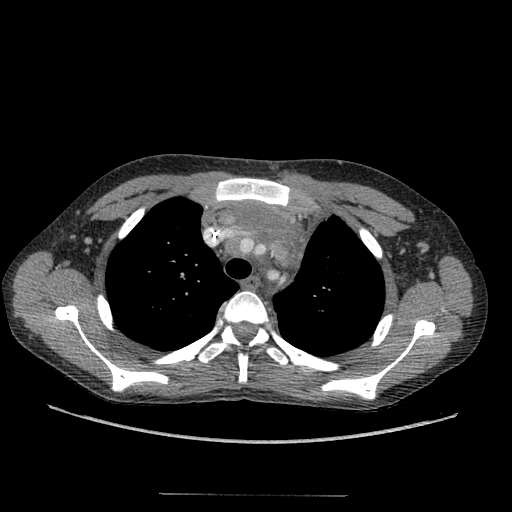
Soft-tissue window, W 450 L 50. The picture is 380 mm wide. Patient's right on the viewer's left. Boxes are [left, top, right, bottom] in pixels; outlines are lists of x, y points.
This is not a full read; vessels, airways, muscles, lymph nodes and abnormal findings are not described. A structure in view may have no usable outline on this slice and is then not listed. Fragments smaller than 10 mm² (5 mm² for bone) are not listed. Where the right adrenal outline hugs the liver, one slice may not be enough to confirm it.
Axial CT, 15-year-old boy, with intravenous and oral contrast.
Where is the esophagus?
Outline 250,276 255,276 259,279 259,286 254,290 243,290 240,286 240,282.
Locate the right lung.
Outline 171,198 184,198 200,206 201,239 215,255 221,274 233,281 237,289 221,302 212,327 204,335 176,349 159,349 129,337 116,324 106,290 106,269 114,249 156,205 with a hole 181,271 186,275 184,280 179,277.
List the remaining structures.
Spinal canal: outline 243,321 249,322 254,328 254,336 246,342 240,341 235,336 234,333 236,325
Left lung: outline 333,216 355,235 377,263 383,277 383,308 375,328 362,343 338,353 317,355 293,345 282,336 274,297 295,280 312,235
Bones: outline 68,305 72,305 77,309 77,319 81,331 86,339 103,357 115,366 122,369 138,372 155,372 161,374 167,378 167,383 157,381 141,381 134,382 121,390 114,390 112,388 113,377 111,370 105,362 87,345 75,324 70,320 59,320 55,316 55,310 58,307 64,307; outline 99,296 102,296 108,304 111,315 111,329 104,324 99,315 97,308 97,299; outline 139,209 143,209 143,214 140,219 123,237 119,237 119,231 126,220; outline 215,328 217,328 215,333 191,359 184,359 175,363 156,363 157,360 164,356 199,340 209,334; outline 227,326 231,328 232,333 239,344 230,343 227,348 223,349 214,356 211,363 206,365 199,359 200,354 210,345 222,341 222,333; outline 235,178 266,180 286,186 289,189 288,201 285,205 282,205 267,203 251,198 239,200 218,200 216,198 218,184 220,182; outline 242,292 251,292 260,300 266,313 266,321 254,323 243,319 234,322 228,320 224,316 225,308 228,303 237,294; outline 240,354 247,356 247,376 245,381 239,380 240,367 238,362 238,356; outline 260,328 263,329 268,335 267,339 262,343 255,343 253,345 250,345 249,343 256,336; outline 269,348 277,349 286,358 287,362 285,364 281,364 274,359 267,352; outline 273,332 293,347 321,360 336,364 336,368 333,370 320,370 308,366 295,364 276,342 272,334; outline 422,319 433,323 435,327 433,334 431,336 422,335 413,343 409,351 379,379 375,388 375,394 372,398 364,397 352,391 335,389 325,391 322,389 323,385 333,380 368,377 386,368 394,362 409,345 413,337 416,322; outline 362,229 366,230 377,242 381,249 380,257 376,256 362,240 360,236 360,231; outline 388,315 391,315 392,319 387,333 377,345 372,345 374,341 374,333 378,324 385,316
Skin surface: outline 161,154 257,160 335,159 374,168 402,182 452,220 483,277 487,314 477,345 460,364 428,385 394,405 371,411 316,409 248,400 130,405 107,401 83,389 37,359 17,340 2,297 1,280 20,251 98,179 128,162